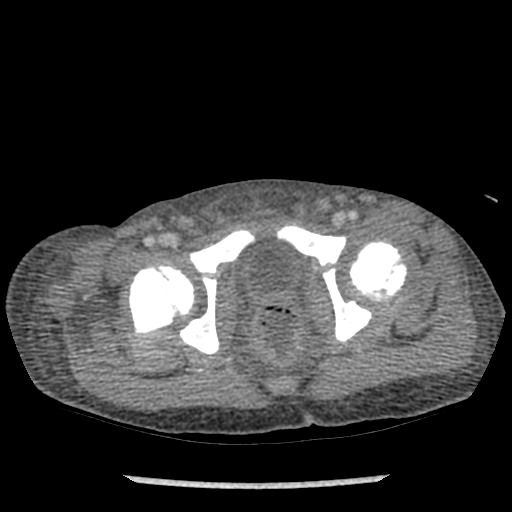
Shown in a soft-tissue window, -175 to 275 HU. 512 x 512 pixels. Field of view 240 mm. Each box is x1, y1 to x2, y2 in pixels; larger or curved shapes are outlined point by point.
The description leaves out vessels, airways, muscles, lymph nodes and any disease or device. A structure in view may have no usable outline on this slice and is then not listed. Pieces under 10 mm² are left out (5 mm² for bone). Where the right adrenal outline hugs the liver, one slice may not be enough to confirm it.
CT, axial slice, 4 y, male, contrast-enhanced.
Outlined structures:
| Label | Position |
|---|---|
| Bladder | x1=244 y1=240 x2=296 y2=293; area 5.2 cm² |
| Rectum | outline [275, 297, 295, 301, 301, 309, 304, 320, 304, 333, 299, 352, 295, 359, 284, 367, 272, 365, 262, 360, 254, 349, 250, 335, 258, 306, 264, 300]; area 6.7 cm² |
| Head of the right femur | outline [148, 264, 166, 264, 183, 271, 194, 286, 195, 299, 189, 312, 182, 319, 151, 333, 142, 333, 134, 328, 130, 319, 129, 291, 135, 272, 141, 266]; area 8.1 cm² |
| Head of the left femur | outline [372, 238, 381, 238, 393, 242, 400, 248, 407, 261, 407, 273, 403, 287, 393, 299, 388, 301, 377, 302, 365, 297, 352, 285, 349, 279, 349, 272, 358, 251, 365, 242]; area 6.4 cm² |
| Remaining bones | outline [203, 277, 208, 277, 216, 281, 214, 316, 218, 348, 215, 352, 210, 354, 200, 351, 197, 348, 185, 343, 180, 336, 181, 330, 192, 320, 200, 318, 207, 310, 208, 297, 206, 287, 202, 279]; outline [239, 230, 246, 230, 249, 232, 253, 236, 253, 240, 246, 244, 233, 260, 220, 262, 216, 266, 216, 271, 211, 274, 208, 272, 201, 272, 196, 268, 190, 259, 190, 254, 209, 247, 219, 242, 231, 233]; outline [285, 226, 296, 226, 320, 235, 344, 237, 345, 244, 334, 263, 328, 262, 324, 265, 321, 265, 315, 256, 302, 253, 292, 243, 284, 238, 278, 237, 278, 231]; outline [332, 268, 335, 270, 335, 282, 342, 299, 346, 303, 354, 301, 357, 305, 371, 313, 371, 317, 368, 322, 345, 341, 341, 341, 336, 338, 335, 312, 329, 290, 323, 276, 324, 272] |
| Body surface (skin) | outline [268, 178, 348, 185, 393, 194, 435, 214, 465, 240, 487, 272, 502, 306, 495, 344, 479, 379, 467, 396, 447, 407, 408, 418, 259, 435, 196, 435, 161, 434, 115, 425, 61, 403, 38, 387, 22, 359, 4, 304, 12, 273, 28, 250, 42, 239, 66, 228, 112, 224, 151, 204, 189, 192, 229, 182] |